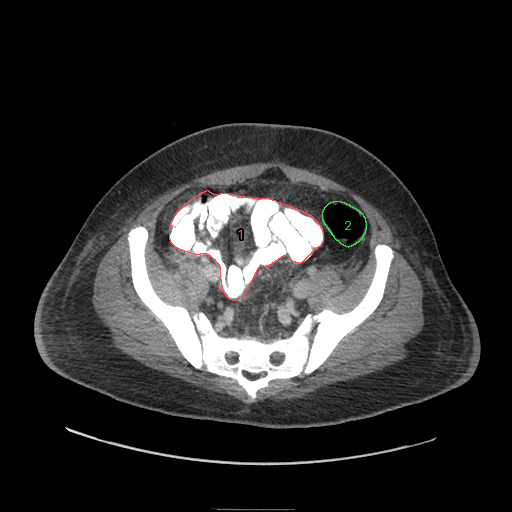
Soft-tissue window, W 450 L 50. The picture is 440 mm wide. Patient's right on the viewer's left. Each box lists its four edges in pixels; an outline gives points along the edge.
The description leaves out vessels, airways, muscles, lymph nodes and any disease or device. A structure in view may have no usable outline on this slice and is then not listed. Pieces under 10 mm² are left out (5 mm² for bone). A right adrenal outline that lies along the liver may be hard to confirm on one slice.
Pediatric CT, axial slice, 15-year-old male, IV and oral contrast given.
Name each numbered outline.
1: small intestine
2: large intestine
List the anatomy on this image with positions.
| Label | Position |
|---|---|
| Small intestine | outline (206, 190) (214, 194) (269, 198) (306, 212) (321, 226) (323, 241) (300, 263) (284, 255) (266, 267) (261, 265) (243, 295) (235, 300) (229, 299) (222, 290) (220, 267) (215, 260) (205, 253) (194, 254) (179, 249) (169, 239) (169, 226) (176, 212) |
| Large intestine | outline (333, 201) (341, 201) (349, 204) (359, 210) (365, 217) (365, 233) (358, 242) (351, 246) (345, 246) (336, 240) (322, 220) (322, 211) (324, 207) |
| Bones | outline (137, 227) (143, 227) (148, 234) (144, 258) (153, 290) (163, 302) (185, 308) (200, 343) (203, 334) (193, 318) (200, 313) (221, 338) (253, 339) (263, 344) (290, 338) (308, 315) (312, 319) (325, 309) (337, 314) (347, 313) (359, 304) (371, 285) (376, 268) (376, 247) (388, 246) (393, 256) (380, 302) (338, 342) (324, 361) (306, 373) (307, 358) (297, 375) (271, 379) (256, 391) (253, 398) (236, 379) (208, 370) (203, 362) (198, 368) (189, 362) (163, 322) (137, 294) (131, 275) (128, 241) (130, 231) with a hole (313, 318) (320, 323) (308, 357) (308, 342) (304, 335) (309, 331) with a hole (230, 350) (239, 354) (239, 361) (231, 366) (224, 358) with a hole (275, 350) (285, 354) (279, 366) (273, 366) (268, 360) with a hole (242, 369) (253, 372) (265, 370) (268, 374) (250, 381) (242, 376) |
| Skin surface | outline (238, 122) (288, 124) (333, 132) (369, 151) (405, 185) (423, 212) (447, 274) (477, 326) (479, 360) (473, 374) (464, 383) (425, 401) (365, 419) (320, 427) (272, 428) (181, 417) (131, 405) (76, 383) (44, 362) (34, 338) (34, 319) (40, 296) (99, 200) (129, 170) (162, 147) (205, 128) |